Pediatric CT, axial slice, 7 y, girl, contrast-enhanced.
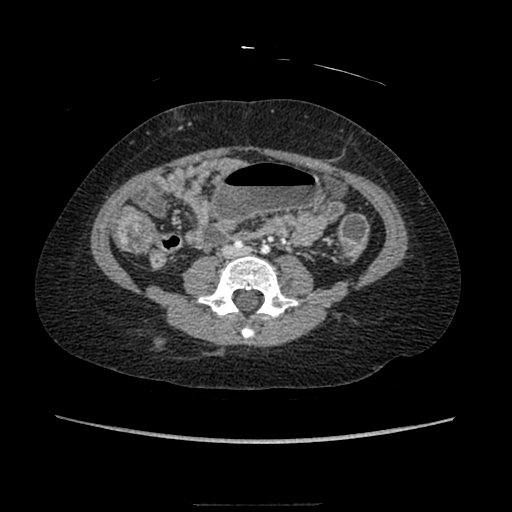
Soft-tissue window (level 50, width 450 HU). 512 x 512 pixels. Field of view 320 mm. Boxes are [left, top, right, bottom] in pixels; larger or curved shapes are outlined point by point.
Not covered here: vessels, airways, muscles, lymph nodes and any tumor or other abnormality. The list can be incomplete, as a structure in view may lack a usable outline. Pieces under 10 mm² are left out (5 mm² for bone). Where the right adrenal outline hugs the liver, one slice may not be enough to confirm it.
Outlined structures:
Small intestine: outline 221,157 244,162 226,173 217,185 211,181 219,171 213,171 201,189 207,198 210,221 235,226 234,232 251,232 278,214 295,217 298,212 312,213 336,200 343,202 345,209 309,246 274,233 246,241 233,240 210,251 185,244 168,254 162,267 152,268 149,256 158,248 159,235 166,232 185,234 194,230 196,216 187,203 169,195 165,217 156,217 133,201 133,193 157,175 164,179 175,168 193,167 204,160; outline 324,175 331,176 344,183 347,186 347,192 341,197 332,196 324,184
Large intestine: outline 126,207 133,207 142,211 155,225 157,240 155,248 151,251 136,255 122,251 116,245 112,236 112,225 116,216; outline 259,161 288,164 312,174 321,185 322,202 309,209 267,211 235,223 225,223 217,219 211,210 211,199 219,183 235,169; outline 349,213 361,214 365,217 368,224 368,238 365,247 361,254 352,260 348,260 345,258 339,243 339,227 343,218
Skeleton: outline 247,256 254,257 260,262 269,265 275,274 279,292 283,296 295,300 297,304 287,306 282,312 274,316 259,313 258,310 262,306 265,297 259,289 252,286 249,289 246,289 245,286 238,287 232,292 231,300 237,308 236,312 219,314 209,304 198,300 201,297 211,296 216,291 222,272 229,263; [242, 328, 253, 337]
Outer skin contour: outline 274,98 310,102 350,119 390,148 421,184 447,225 459,261 459,299 443,334 425,350 395,359 354,383 319,389 255,391 192,389 131,377 80,359 58,345 38,315 34,295 36,268 54,223 97,162 134,128 170,108 207,100